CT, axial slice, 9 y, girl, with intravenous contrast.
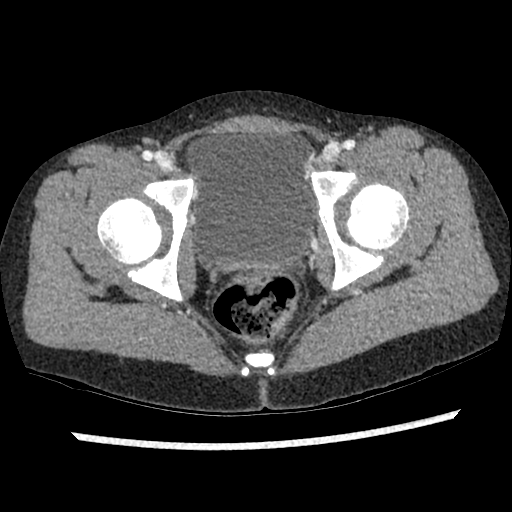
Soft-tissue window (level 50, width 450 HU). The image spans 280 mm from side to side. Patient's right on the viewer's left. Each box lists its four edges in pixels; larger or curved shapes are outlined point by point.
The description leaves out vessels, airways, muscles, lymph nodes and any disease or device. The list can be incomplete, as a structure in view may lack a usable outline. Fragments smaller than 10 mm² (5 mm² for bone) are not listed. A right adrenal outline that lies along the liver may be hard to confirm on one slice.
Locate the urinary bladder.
Outline (272, 133) (299, 134) (311, 148) (308, 174) (315, 201) (315, 219) (308, 246) (297, 255) (280, 259) (221, 267) (202, 266) (194, 245) (195, 179) (187, 161) (187, 143) (204, 135).
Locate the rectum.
Outline (270, 272) (290, 275) (300, 288) (299, 304) (284, 330) (274, 340) (262, 345) (247, 343) (223, 331) (210, 314) (210, 305) (215, 295) (232, 276).
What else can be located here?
- Right femoral head: outline (125, 197) (133, 197) (147, 205) (161, 231) (161, 241) (157, 249) (147, 259) (137, 263) (118, 261) (104, 247) (97, 234) (97, 223) (102, 212) (112, 203)
- Left femoral head: outline (369, 185) (384, 185) (392, 188) (404, 198) (408, 208) (408, 218) (402, 233) (393, 244) (383, 249) (362, 245) (351, 235) (348, 227) (352, 200) (363, 188)
- Other bones: outline (188, 178) (193, 181) (194, 195) (189, 201) (186, 226) (178, 250) (176, 277) (181, 299) (176, 300) (133, 281) (128, 276) (128, 272) (143, 267) (153, 259) (162, 259) (168, 253) (171, 245) (172, 214) (165, 206) (144, 192) (146, 186) (153, 182); left=246, top=353, right=273, bottom=366; outline (328, 170) (353, 172) (356, 177) (355, 182) (351, 183) (347, 191) (333, 204) (333, 219) (340, 239) (349, 246) (355, 246) (367, 253) (383, 257) (382, 262) (375, 269) (338, 289) (332, 288) (335, 259) (319, 216) (320, 206) (311, 180) (312, 172)
- Outer skin contour: outline (242, 90) (280, 92) (344, 112) (414, 122) (451, 139) (476, 161) (510, 221) (510, 293) (499, 330) (490, 344) (472, 355) (411, 379) (352, 397) (308, 409) (265, 410) (232, 416) (141, 403) (38, 372) (25, 362) (1, 298) (0, 241) (1, 230) (30, 176) (48, 159) (71, 146) (149, 122) (207, 96)